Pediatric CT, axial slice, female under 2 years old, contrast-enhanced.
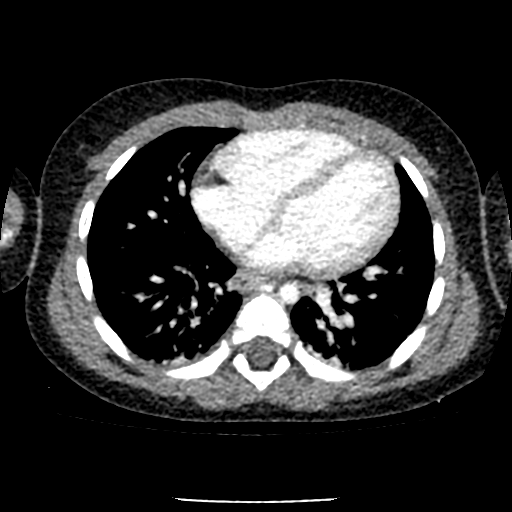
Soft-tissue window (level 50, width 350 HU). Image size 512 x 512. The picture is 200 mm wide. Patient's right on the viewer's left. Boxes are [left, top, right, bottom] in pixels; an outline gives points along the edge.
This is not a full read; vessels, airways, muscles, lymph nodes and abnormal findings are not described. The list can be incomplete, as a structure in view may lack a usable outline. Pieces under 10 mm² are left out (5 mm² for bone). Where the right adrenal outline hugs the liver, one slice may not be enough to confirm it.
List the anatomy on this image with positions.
- Right lung: outline 189,127 230,128 236,132 212,147 195,169 188,186 181,177 177,190 182,197 188,197 202,230 234,268 229,277 223,281 212,279 207,286 216,300 233,292 241,302 224,331 206,347 200,344 190,356 174,346 167,356 144,357 126,344 98,305 88,265 88,237 100,197 128,161 160,136 with a hole 179,266 187,266 196,274 199,283 196,310 201,316 201,323 193,330 186,326 184,316 178,318 172,329 167,326 176,306 180,301 186,305 193,289 193,282 177,269
- Heart: outline 270,127 329,130 357,140 389,160 399,182 400,199 393,232 378,253 346,273 321,279 292,279 258,273 240,267 224,256 192,207 192,181 209,156 230,138 248,130
- Esophagus: [234, 273, 256, 291]
- Spinal canal: outline 257,338 266,338 271,342 274,349 273,360 270,365 265,369 259,369 255,367 248,359 248,349 251,343
- Left lung: outline 399,169 415,187 429,217 433,251 431,283 419,320 412,329 400,329 403,338 382,359 362,365 362,358 355,350 363,342 356,336 358,324 352,309 366,302 374,303 380,295 376,291 360,293 352,290 350,281 357,278 362,284 370,284 382,278 385,285 387,276 405,276 408,273 403,263 392,268 375,259 400,224 402,184
- Bones: [76, 257, 91, 299]; [79, 201, 93, 238]; [94, 317, 129, 359]; outline 132,147 134,147 135,149 131,156 111,178 107,179 107,172 111,165 124,152; outline 224,342 227,344 229,349 228,354 212,373 201,377 188,379 173,377 167,373 171,370 196,366 207,361 220,349; outline 262,294 275,300 282,307 286,315 288,327 284,331 289,335 290,340 287,346 275,341 268,335 259,334 246,341 238,343 233,342 232,337 234,333 241,329 236,321 244,306; outline 238,354 243,355 247,362 248,368 253,372 270,372 274,368 278,359 284,355 287,358 289,365 280,375 273,379 263,389 259,390 234,365 233,361; outline 298,342 301,343 301,347 310,356 326,365 335,367 343,372 350,374 352,377 346,380 332,381 311,375 294,354 294,350; [390, 327, 425, 367]; [401, 157, 427, 196]; [427, 277, 444, 314]; [433, 223, 445, 262]
- Skin surface: outline 179,77 251,86 322,79 374,82 416,98 453,130 478,169 510,204 507,212 511,272 506,303 510,303 510,307 491,353 474,379 433,403 380,418 322,424 200,424 153,417 113,405 79,386 46,358 30,333 21,299 12,290 1,286 0,231 5,207 1,203 18,181 34,174 43,165 62,132 94,102 125,86